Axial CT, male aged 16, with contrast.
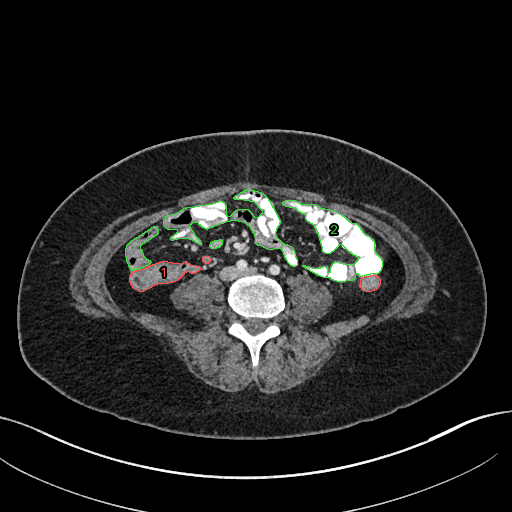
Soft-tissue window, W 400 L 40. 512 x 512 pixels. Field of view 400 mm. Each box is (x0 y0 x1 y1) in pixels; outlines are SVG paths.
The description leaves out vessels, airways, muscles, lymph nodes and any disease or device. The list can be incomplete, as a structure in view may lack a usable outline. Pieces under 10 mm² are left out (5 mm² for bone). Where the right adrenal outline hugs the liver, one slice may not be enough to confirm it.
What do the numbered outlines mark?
1: large intestine
2: small intestine
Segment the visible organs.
Small intestine at outline M153 226L157 227L158 233L140 246L143 255L151 262L148 265L138 269H130L125 256L126 245L131 240Z; outline M246 189L261 192L268 198L280 220L275 234L283 243L293 248L297 265H290L280 248L267 249L257 245L250 227L242 221H226L207 229L197 222H193L190 227L201 244L188 238L170 239L177 230L167 229L163 225V219L186 207L222 201L226 205L228 216L237 209H248L257 217L262 211L253 201L233 198Z; (209 239 222 248); outline M285 200H295L301 204H315L321 208L333 210L350 222L356 223L374 241V250L382 260L381 270L378 273L362 276L357 273L354 279L342 282L320 276L305 268L302 265L312 268L325 266L329 272L334 262L353 264L358 258L341 244L330 253L323 252L314 226L305 219L303 213L294 207L283 205L282 202Z. Large intestine: outline M162 261L180 264L186 261L191 265L199 266L200 269L194 273L187 271L175 281L158 283L143 291H139L132 287L129 281V276L133 271L140 270Z; (202 256 210 263); (360 275 380 291). Bones at (228 276 284 317); outline M234 323L240 324L251 336H256L262 333L272 325L276 326L279 329V333L277 335L268 338L261 345L256 365L252 363V356L250 350L245 342L230 333L229 329Z. Skin surface: outline M241 130H298L343 140L374 152L414 174L449 205L479 259L487 308L483 335L475 356L446 387L382 419L340 431L294 439L231 441L175 435L87 409L59 393L26 364L18 341V292L30 249L52 213L93 176L135 152L188 136Z.